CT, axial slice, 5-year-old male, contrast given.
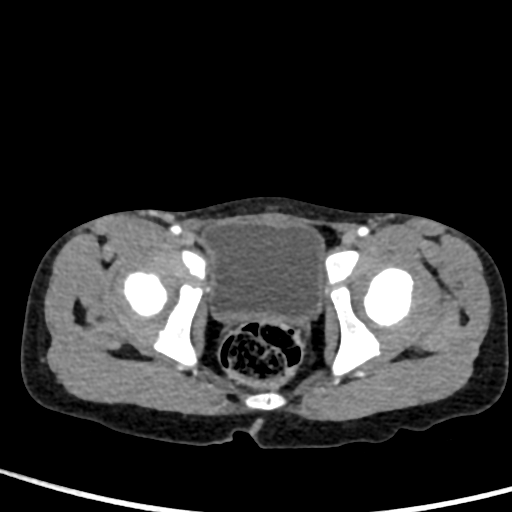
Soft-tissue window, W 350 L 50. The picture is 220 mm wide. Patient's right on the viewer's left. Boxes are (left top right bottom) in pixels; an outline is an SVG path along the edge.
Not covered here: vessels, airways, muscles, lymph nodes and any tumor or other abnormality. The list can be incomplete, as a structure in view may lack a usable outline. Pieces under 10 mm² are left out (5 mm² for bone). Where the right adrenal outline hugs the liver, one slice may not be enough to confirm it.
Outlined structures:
- Right femoral head: outline M135 272H148L152 274L163 286L165 302L159 310L150 315H144L138 312L126 297V280L131 274Z
- Urinary bladder: outline M237 219L295 223L318 232L323 246L322 303L316 315L304 321H292L265 314L230 317L211 312L212 262L203 240V230L213 223Z
- Rectum: outline M250 318L289 323L303 336V361L283 387L272 390L248 387L225 374L218 363L217 353L224 337Z
- Left femoral head: outline M389 268L403 270L411 277V292L407 313L397 321L385 325L376 322L366 313L365 297L374 277Z
- Other bones: outline M184 285L199 288L201 290V295L191 319L189 329V342L195 355V362L191 365L183 364L158 351L154 347L159 338V333L165 328L171 313L178 304L180 290Z; (182 251 204 278); (247 394 283 409); outline M344 251L356 252L358 255L357 261L352 268L351 272L347 276L339 281L331 283L326 267V260L329 256Z; outline M341 287L346 288L349 292L351 310L355 317L377 341L379 353L348 371L336 374L333 365L340 348L341 328L331 293Z
- Skin surface: outline M260 196L294 198L362 212L418 215L455 228L476 241L495 263L510 296V382L500 396L480 412L376 443L327 449H270L246 439L196 446L135 437L52 411L31 395L22 376L20 359L26 303L40 261L61 236L80 224L114 212L185 210Z